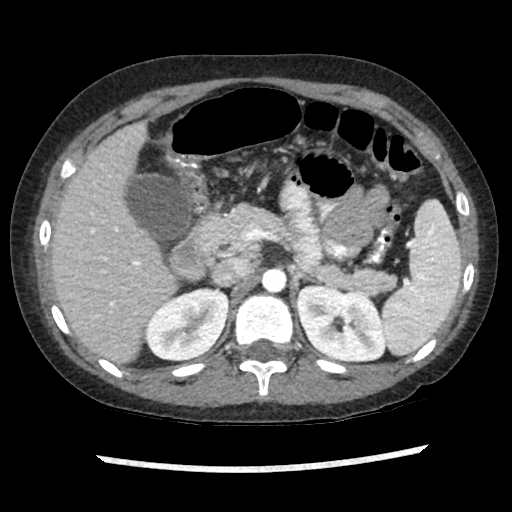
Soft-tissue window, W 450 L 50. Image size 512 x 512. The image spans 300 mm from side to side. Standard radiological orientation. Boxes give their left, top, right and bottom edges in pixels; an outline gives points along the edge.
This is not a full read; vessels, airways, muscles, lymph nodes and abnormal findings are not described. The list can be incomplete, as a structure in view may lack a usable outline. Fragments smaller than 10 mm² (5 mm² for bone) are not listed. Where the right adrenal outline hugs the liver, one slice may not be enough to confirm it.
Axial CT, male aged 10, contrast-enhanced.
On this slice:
The spinal canal is at left=249, top=338, right=276, bottom=361. Liver: outline (139, 121) (146, 123) (147, 132) (135, 169) (123, 183) (121, 202) (135, 225) (158, 245) (168, 269) (179, 284) (175, 293) (160, 303) (147, 318) (136, 358) (128, 363) (118, 363) (90, 351) (68, 323) (53, 277) (52, 240) (60, 205) (77, 171) (106, 137); 62.2 cm². The gallbladder is at outline (140, 173) (160, 173) (170, 176) (184, 189) (189, 200) (190, 223) (178, 237) (168, 241) (159, 241) (143, 230) (130, 215) (124, 200) (124, 188) (130, 177); 12.3 cm². Spleen: outline (430, 198) (441, 204) (457, 239) (460, 254) (457, 291) (444, 321) (434, 334) (412, 352) (395, 355) (386, 344) (382, 307) (411, 279) (409, 252) (415, 237) (414, 220) (422, 202); 25.6 cm². The pancreas is at outline (242, 201) (269, 210) (279, 216) (285, 224) (289, 241) (286, 241) (265, 227) (250, 226) (239, 238) (239, 250) (229, 257) (216, 261) (208, 242) (209, 229) (234, 205); left=316, top=264, right=397, bottom=295; 13.9 cm². The duodenum is at outline (208, 211) (214, 211) (220, 215) (207, 230) (207, 244) (213, 257) (213, 263) (202, 280) (195, 282) (185, 281) (177, 277) (171, 271) (167, 264) (167, 257) (171, 249) (190, 232) (197, 219); 7.3 cm². Small intestine at outline (310, 148) (336, 153) (350, 165) (356, 180) (365, 188) (383, 182) (390, 193) (384, 206) (383, 224) (373, 230) (371, 241) (358, 257) (350, 262) (322, 260) (315, 266) (313, 275) (295, 262) (290, 233) (276, 199) (282, 177) (292, 160); 32.5 cm². The large intestine is at outline (248, 84) (281, 88) (305, 102) (326, 100) (341, 107) (367, 110) (379, 124) (405, 137) (420, 156) (423, 170) (407, 181) (393, 181) (383, 169) (372, 163) (368, 155) (352, 148) (335, 133) (300, 126) (287, 137) (204, 161) (201, 168) (212, 206) (192, 220) (190, 196) (164, 163) (158, 149) (158, 136) (178, 113) (194, 102); outline (392, 199) (397, 199) (399, 201) (401, 215) (399, 226) (387, 256) (380, 266) (362, 266) (361, 263) (364, 255) (386, 222) (386, 206) (388, 202); 51.8 cm². Left adrenal gland at outline (290, 263) (293, 263) (299, 270) (322, 283) (317, 284) (300, 278) (298, 280) (298, 291) (296, 291) (293, 285) (292, 277) (286, 267); 1.2 cm². Right kidney at outline (199, 288) (215, 288) (223, 292) (228, 299) (226, 320) (220, 335) (207, 351) (190, 359) (174, 361) (158, 357) (146, 340) (146, 325) (150, 317) (166, 301); 15.8 cm². Left kidney at outline (309, 285) (343, 293) (352, 291) (366, 296) (379, 316) (385, 345) (383, 354) (369, 361) (350, 362) (336, 359) (315, 348) (304, 330) (297, 307) (299, 291); 18.0 cm². The bones are at left=39, top=221, right=50, bottom=245; left=52, top=306, right=68, bottom=333; left=62, top=160, right=75, bottom=177; left=99, top=359, right=121, bottom=376; left=172, top=363, right=203, bottom=376; left=236, top=296, right=291, bottom=344; outline (248, 360) (255, 360) (263, 364) (269, 361) (281, 361) (285, 365) (286, 369) (282, 372) (273, 372) (269, 376) (267, 393) (261, 395) (259, 392) (259, 384) (256, 375) (253, 372) (244, 371) (239, 367) (243, 362); left=317, top=359, right=345, bottom=372; left=413, top=340, right=435, bottom=360; left=456, top=193, right=469, bottom=215; left=463, top=265, right=473, bottom=289. Skin surface: outline (297, 53) (358, 58) (400, 74) (435, 103) (472, 153) (491, 193) (498, 235) (495, 284) (477, 332) (459, 360) (440, 379) (393, 405) (348, 419) (286, 425) (187, 423) (126, 413) (91, 399) (67, 381) (39, 349) (24, 321) (14, 290) (10, 262) (12, 206) (20, 178) (37, 144) (55, 118) (81, 91) (125, 66) (183, 54).